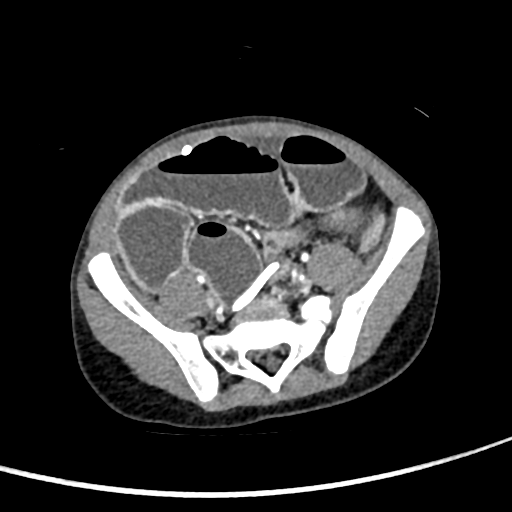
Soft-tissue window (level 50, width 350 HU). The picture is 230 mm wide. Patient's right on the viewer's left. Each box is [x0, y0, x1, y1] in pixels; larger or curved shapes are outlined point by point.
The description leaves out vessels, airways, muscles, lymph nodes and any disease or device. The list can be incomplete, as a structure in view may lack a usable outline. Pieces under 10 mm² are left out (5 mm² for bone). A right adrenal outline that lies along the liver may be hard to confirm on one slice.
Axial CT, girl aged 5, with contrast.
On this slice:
| Label | Position |
|---|---|
| Small intestine | outline 296,132 326,138 361,164 366,173 365,185 347,202 351,206 365,208 366,220 361,228 350,232 320,229 318,220 325,214 323,211 305,212 280,227 263,225 233,213 197,215 198,219 226,222 244,232 253,242 261,260 261,269 243,294 226,307 217,300 204,277 188,268 155,292 144,290 134,281 124,264 115,236 118,195 134,175 158,159 214,134 274,139 |
| Large intestine | outline 302,221 312,221 315,225 310,233 298,245 288,247 285,250 285,255 290,265 288,273 278,282 274,284 269,283 266,276 262,248 262,236 264,232 267,230 287,228; outline 376,205 381,208 384,214 383,231 377,244 371,249 361,253 358,251 360,235 370,218 374,206 |
| Bones | outline 100,253 109,255 128,291 162,325 174,331 189,332 197,336 203,356 217,375 216,393 210,400 200,400 170,351 151,333 122,313 101,292 88,268 90,261; outline 316,296 329,299 330,319 321,322 325,329 315,347 291,369 276,392 259,381 229,372 204,345 207,337 226,335 244,322 283,318 302,325 307,321 302,316 301,307 with a hole 281,342 288,343 291,351 272,377 244,356 249,349 271,347; outline 400,207 412,211 419,218 424,232 407,250 377,291 363,318 347,369 342,373 335,373 326,364 326,344 336,328 346,298 359,291 381,263 |
| Skin surface | outline 245,115 290,118 349,138 383,159 419,192 433,215 439,242 440,287 430,333 420,353 400,375 367,395 334,407 228,429 177,428 127,418 112,410 95,394 82,374 74,350 70,282 83,230 108,185 146,148 183,128 |